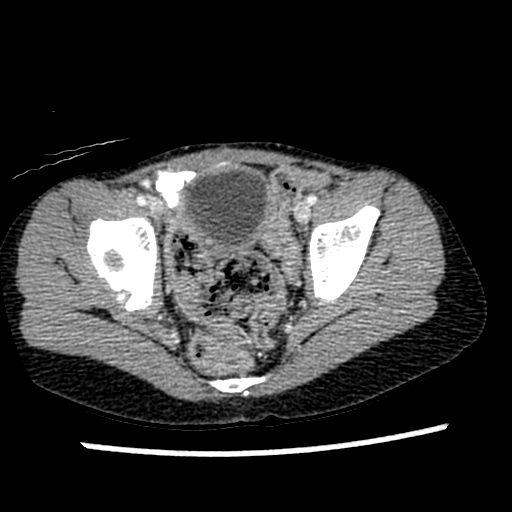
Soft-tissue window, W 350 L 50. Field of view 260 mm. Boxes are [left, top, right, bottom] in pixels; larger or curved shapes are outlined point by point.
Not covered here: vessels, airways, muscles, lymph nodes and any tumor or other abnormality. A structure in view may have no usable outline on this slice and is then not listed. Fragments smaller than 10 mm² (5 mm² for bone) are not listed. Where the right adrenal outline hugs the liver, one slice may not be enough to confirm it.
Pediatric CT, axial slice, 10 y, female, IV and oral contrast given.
Structures:
Small bowel: outline 184,168 195,170 195,173 185,183 179,192 176,207 174,209 170,209 166,206 154,190 152,184 153,173 156,170 172,170. Large bowel at outline 283,165 323,172 329,175 329,180 322,187 302,194 291,208 290,224 302,252 301,278 296,288 288,287 286,308 275,322 273,350 261,359 256,354 247,323 218,320 199,325 178,311 170,297 164,274 165,223 174,212 193,234 210,247 221,252 242,251 258,239 268,221 272,208 271,173. The bladder is at outline 231,165 247,166 263,173 269,183 271,204 267,219 254,242 241,249 225,251 207,244 188,226 182,215 180,199 184,188 194,177. Rectum: outline 216,323 237,323 246,328 255,361 255,366 251,371 242,375 210,377 198,373 191,367 187,347 192,336 198,330. Bone at outline 128,218 141,218 149,224 155,239 156,258 151,298 143,307 131,311 126,308 130,293 124,289 115,290 99,274 88,251 90,229 95,221; [214, 378, 260, 391]; outline 365,206 376,209 378,215 355,276 334,299 326,300 318,297 314,293 310,262 310,241 313,232 324,224 345,220. Body surface (skin): outline 245,141 287,144 336,158 385,166 425,189 448,215 481,282 486,316 477,339 445,365 379,397 344,411 302,419 269,419 238,425 157,425 96,411 41,387 24,363 1,300 1,235 18,214 45,190 71,176 120,168 180,146.